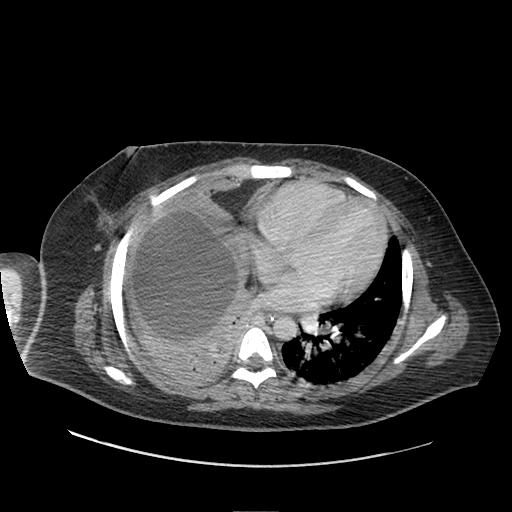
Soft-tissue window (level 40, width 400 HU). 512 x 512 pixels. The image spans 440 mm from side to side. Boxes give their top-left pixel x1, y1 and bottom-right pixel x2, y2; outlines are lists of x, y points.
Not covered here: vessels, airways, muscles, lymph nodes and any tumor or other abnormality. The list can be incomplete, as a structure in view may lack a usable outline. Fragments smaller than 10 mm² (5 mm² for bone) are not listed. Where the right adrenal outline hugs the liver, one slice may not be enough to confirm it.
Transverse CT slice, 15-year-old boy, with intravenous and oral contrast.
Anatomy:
[{"structure": "liver", "location": ["outline [179, 205, 196, 206, 207, 211, 230, 236, 244, 270, 237, 309, 226, 330, 212, 342, 191, 349, 171, 349, 152, 341, 134, 316, 127, 290, 128, 262, 143, 226, 158, 212]"]},
{"structure": "spinal canal", "location": ["x1=247 y1=354 x2=263 y2=367"]},
{"structure": "heart", "location": ["outline [294, 179, 316, 180, 352, 196, 367, 198, 381, 209, 386, 224, 383, 255, 366, 287, 344, 303, 316, 311, 283, 312, 263, 306, 259, 300, 262, 286, 252, 260, 249, 234, 254, 227, 254, 207, 273, 187]"]},
{"structure": "esophagus", "location": ["x1=265 y1=311 x2=278 y2=324"]},
{"structure": "left lung", "location": ["outline [393, 237, 401, 254, 403, 301, 393, 329, 380, 351, 359, 372, 346, 379, 314, 383, 299, 376, 284, 362, 282, 346, 298, 338, 303, 356, 309, 360, 339, 344, 343, 339, 342, 325, 327, 319, 322, 321, 321, 315, 347, 306, 368, 288]"]},
{"structure": "bones", "location": ["outline [107, 367, 112, 367, 119, 370, 130, 381, 130, 383, 126, 383, 122, 379, 115, 379, 112, 377, 107, 372]", "outline [129, 232, 131, 233, 129, 235, 126, 247, 124, 273, 121, 285, 122, 319, 126, 338, 126, 346, 122, 340, 116, 325, 111, 300, 109, 296, 109, 288, 113, 259, 117, 247]", "outline [192, 177, 195, 178, 194, 181, 186, 187, 156, 205, 152, 203, 152, 197, 157, 197, 162, 192]", "outline [239, 368, 243, 368, 253, 373, 261, 372, 266, 368, 270, 368, 275, 372, 275, 375, 266, 378, 260, 382, 257, 387, 255, 387, 251, 382, 233, 376, 234, 372]", "x1=239 y1=327 x2=272 y2=360", "x1=251 y1=166 x2=290 y2=178", "outline [346, 178, 350, 178, 368, 189, 374, 194, 375, 197, 374, 198, 367, 196, 358, 191, 347, 182]", "outline [442, 316, 445, 318, 443, 321, 443, 325, 433, 337, 424, 341, 402, 360, 395, 362, 395, 360, 400, 355, 409, 350, 416, 343, 426, 332, 429, 326]", "x1=402 y1=251 x2=412 y2=306"]},
{"structure": "skin surface", "location": ["outline [194, 140, 332, 144, 359, 148, 401, 166, 418, 178, 449, 218, 485, 283, 497, 312, 497, 339, 479, 379, 469, 387, 405, 413, 360, 427, 257, 433, 184, 427, 130, 417, 33, 376, 22, 360, 8, 322, 1, 293, 1, 252, 35, 254, 40, 248, 46, 225, 60, 202, 92, 171, 121, 150, 131, 146]"]}]